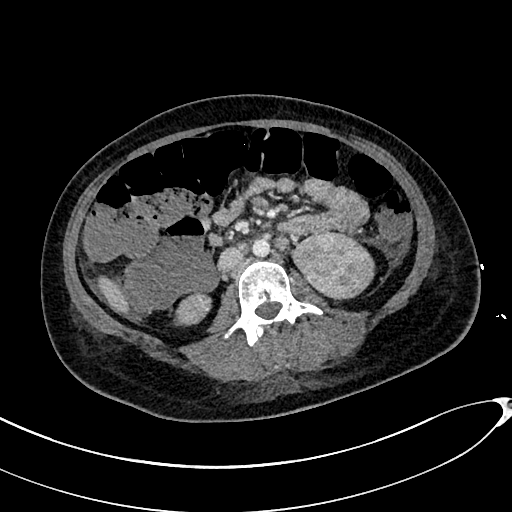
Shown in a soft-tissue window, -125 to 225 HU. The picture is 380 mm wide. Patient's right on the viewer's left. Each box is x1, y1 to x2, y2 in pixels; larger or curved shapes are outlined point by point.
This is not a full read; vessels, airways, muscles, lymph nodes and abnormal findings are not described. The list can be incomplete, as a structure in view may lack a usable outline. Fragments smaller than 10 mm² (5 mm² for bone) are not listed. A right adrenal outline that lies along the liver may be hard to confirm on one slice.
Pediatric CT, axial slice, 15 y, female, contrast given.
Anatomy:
Liver at x1=97 y1=276 x2=128 y2=312. The small intestine is at x1=208 y1=232 x2=223 y2=247; outline [256, 176, 275, 180, 288, 177, 296, 182, 316, 179, 348, 188, 367, 203, 368, 222, 353, 234, 327, 229, 301, 237, 283, 233, 274, 227, 276, 223, 298, 214, 328, 210, 307, 195, 300, 195, 295, 188, 286, 193, 273, 189, 263, 191, 259, 195, 265, 198, 267, 207, 257, 207, 246, 201, 242, 213, 235, 220, 225, 226, 217, 225, 211, 215, 229, 203]. Large intestine: outline [259, 126, 297, 128, 337, 138, 341, 142, 339, 175, 327, 181, 305, 174, 264, 175, 236, 170, 230, 176, 227, 189, 208, 214, 210, 227, 204, 244, 217, 268, 218, 285, 211, 291, 181, 295, 163, 311, 137, 316, 115, 276, 131, 260, 120, 254, 108, 262, 97, 264, 89, 260, 81, 248, 82, 224, 96, 192, 123, 163, 158, 146, 224, 128, 251, 130]; outline [354, 152, 368, 154, 383, 164, 392, 173, 398, 187, 409, 199, 413, 211, 413, 234, 410, 239, 399, 245, 391, 246, 379, 235, 371, 216, 370, 203, 355, 190, 346, 171, 347, 159]. Right kidney at x1=173 y1=294 x2=211 y2=326. The left kidney is at outline [320, 232, 344, 234, 360, 244, 371, 255, 374, 261, 372, 277, 365, 288, 356, 295, 345, 299, 335, 299, 325, 295, 306, 279, 293, 261, 292, 250, 312, 234]. The bones are at outline [256, 262, 270, 262, 280, 266, 287, 276, 292, 296, 298, 302, 308, 303, 322, 312, 320, 314, 304, 312, 296, 316, 292, 323, 284, 318, 260, 324, 262, 333, 250, 345, 243, 328, 237, 327, 231, 332, 230, 329, 241, 316, 238, 286, 240, 276, 247, 267] with a hole [268, 298, 282, 304, 279, 313, 273, 320, 265, 320, 254, 313, 255, 308]. The skin surface is at outline [236, 94, 285, 96, 344, 110, 387, 130, 433, 169, 465, 220, 480, 266, 477, 311, 469, 329, 454, 347, 412, 371, 364, 391, 312, 409, 252, 421, 197, 423, 157, 417, 97, 393, 67, 369, 50, 340, 40, 293, 44, 240, 62, 192, 97, 152, 153, 116, 196, 100].